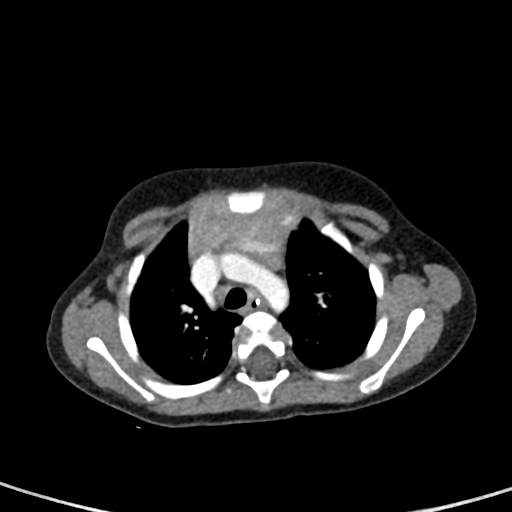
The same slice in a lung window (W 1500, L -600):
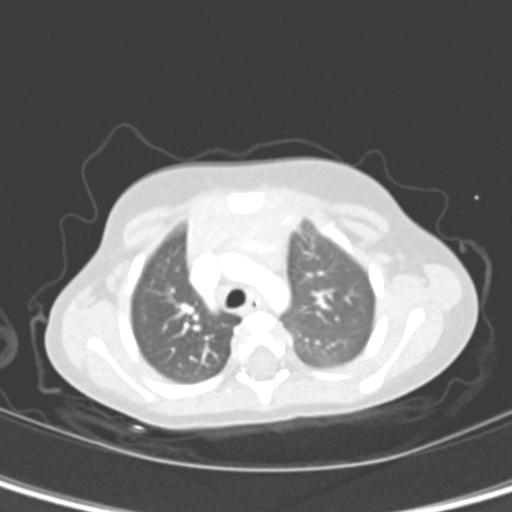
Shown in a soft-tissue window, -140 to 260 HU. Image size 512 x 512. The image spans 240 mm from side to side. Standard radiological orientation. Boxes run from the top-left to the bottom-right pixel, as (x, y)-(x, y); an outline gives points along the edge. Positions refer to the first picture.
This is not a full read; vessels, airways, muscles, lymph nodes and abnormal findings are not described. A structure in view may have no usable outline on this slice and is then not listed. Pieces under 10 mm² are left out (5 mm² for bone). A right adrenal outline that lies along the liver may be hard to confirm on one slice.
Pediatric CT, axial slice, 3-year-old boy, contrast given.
Structures:
The spinal canal is at (248, 347)-(278, 379). Right lung: outline (180, 224) (186, 229) (189, 282) (211, 312) (224, 310) (240, 318) (233, 328) (231, 350) (224, 367) (217, 374) (194, 383) (173, 381) (146, 361) (136, 342) (130, 318) (132, 294) (147, 260) with a hole (181, 303) (191, 305) (198, 318) (195, 320) (191, 314) (182, 314). Left lung: outline (303, 218) (314, 222) (323, 234) (365, 267) (376, 297) (375, 324) (363, 352) (340, 368) (314, 369) (304, 365) (295, 356) (292, 340) (279, 319) (289, 300) (283, 272) (288, 238). Thymus at outline (208, 209) (220, 209) (238, 215) (272, 210) (281, 218) (279, 228) (282, 238) (276, 241) (255, 241) (233, 235) (215, 243) (191, 260) (188, 256) (190, 223) (197, 214). Esophagus: (239, 293)-(265, 315). Bones: outline (92, 337) (97, 337) (101, 340) (108, 353) (120, 369) (136, 384) (150, 393) (153, 396) (153, 399) (148, 400) (138, 390) (126, 381) (100, 353) (90, 349) (87, 346) (87, 341); (118, 315)-(136, 360); (127, 255)-(143, 292); outline (218, 377) (219, 380) (211, 388) (191, 396) (177, 398) (167, 397) (158, 393) (152, 389) (146, 382) (147, 380) (150, 380) (163, 385) (189, 386) (200, 384); (228, 193)-(263, 212); outline (281, 370) (287, 370) (288, 374) (273, 388) (269, 396) (269, 400) (266, 403) (260, 400) (258, 394) (250, 385) (240, 381) (236, 377) (239, 373) (242, 372) (253, 382) (268, 382) (273, 380); outline (256, 312) (264, 312) (270, 315) (275, 320) (275, 322) (267, 331) (267, 334) (273, 342) (282, 342) (284, 350) (282, 355) (277, 356) (264, 343) (259, 343) (251, 350) (245, 358) (242, 359) (238, 356) (238, 346) (240, 344) (246, 344) (253, 333) (247, 326) (244, 325) (243, 322) (246, 317); (317, 372)-(340, 379); outline (328, 224) (330, 224) (347, 240) (351, 248) (350, 251) (330, 235) (322, 231) (322, 229); outline (417, 308) (423, 310) (423, 320) (412, 332) (385, 372) (380, 385) (375, 389) (363, 392) (360, 388) (361, 383) (377, 373) (390, 359) (404, 336) (407, 319) (410, 313); (366, 318)-(386, 357); (369, 264)-(383, 296). Skin surface at outline (293, 160) (330, 162) (369, 178) (458, 261) (473, 289) (475, 318) (465, 343) (443, 369) (401, 395) (361, 409) (266, 422) (188, 428) (165, 427) (138, 419) (93, 398) (62, 375) (51, 359) (47, 344) (52, 311) (64, 290) (95, 254) (115, 206) (128, 190) (146, 178) (177, 168).